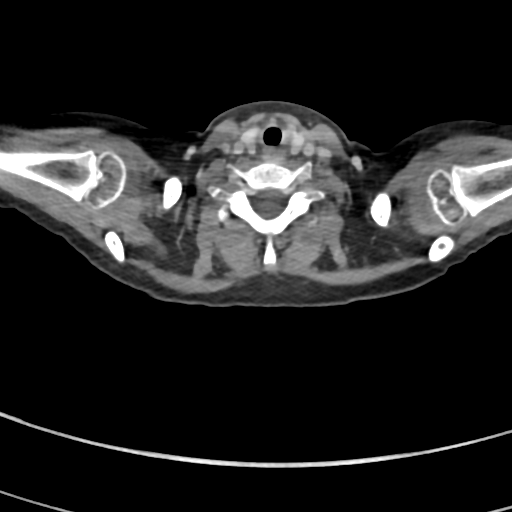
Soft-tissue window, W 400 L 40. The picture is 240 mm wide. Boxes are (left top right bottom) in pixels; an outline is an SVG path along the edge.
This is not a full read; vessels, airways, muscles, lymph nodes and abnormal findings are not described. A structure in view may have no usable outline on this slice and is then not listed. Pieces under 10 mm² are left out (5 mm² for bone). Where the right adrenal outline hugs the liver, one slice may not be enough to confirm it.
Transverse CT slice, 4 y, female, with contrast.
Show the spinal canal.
At (254 188 284 218).
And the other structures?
- Skeleton: outline M104 148H109L124 162L125 183L115 200L101 209L93 206L90 208L80 199L78 201L49 185L4 170L0 163L1 153L79 154L91 151L96 156Z; (105 232 123 260); (163 178 181 208); outline M314 188L321 190L324 193V196L321 199L311 201L303 213L295 217L278 233L258 231L246 220L236 214L231 209L228 201L235 192L243 191L251 209L260 218L267 221L279 216L285 210L290 198L296 192Z; (235 164 303 188); (264 242 275 263); (371 194 390 225); outline M509 159L511 164L509 195L488 205L475 215L466 210L455 224L446 223L434 212L433 201L427 192V180L434 169L444 167L450 172L455 167L473 168Z; (429 236 453 260)
- Outer skin contour: outline M260 101L290 102L313 109L354 139L372 147L391 145L422 128L446 121L510 123V235L493 241L429 283L392 296L324 307H213L163 301L120 283L92 265L58 236L15 211L1 209V107L28 113L102 112L155 130L181 132L199 128L236 106Z